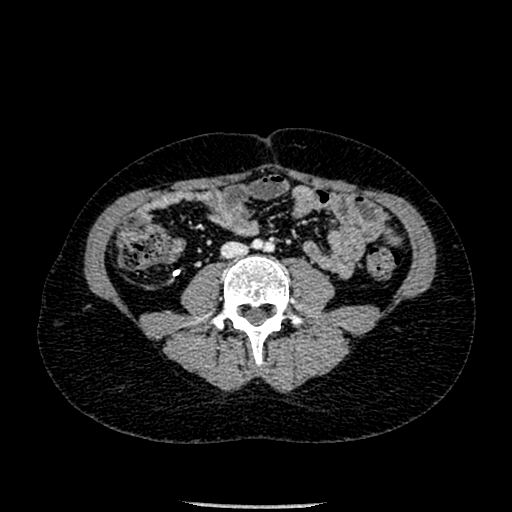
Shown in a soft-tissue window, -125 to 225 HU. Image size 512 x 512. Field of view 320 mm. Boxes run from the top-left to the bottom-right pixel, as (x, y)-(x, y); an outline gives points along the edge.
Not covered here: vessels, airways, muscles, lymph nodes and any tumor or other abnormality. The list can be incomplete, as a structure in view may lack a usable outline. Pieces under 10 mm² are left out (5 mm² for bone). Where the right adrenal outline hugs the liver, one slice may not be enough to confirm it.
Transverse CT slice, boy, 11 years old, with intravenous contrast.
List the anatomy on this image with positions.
Large bowel: outline (133, 213) (151, 217) (164, 228) (185, 240) (183, 250) (175, 261) (152, 270) (127, 270) (120, 265) (115, 246) (116, 232) (122, 219); (366, 245)-(399, 280). The small bowel is at outline (268, 173) (282, 177) (290, 187) (309, 185) (356, 194) (377, 203) (387, 213) (391, 227) (399, 236) (399, 243) (393, 246) (380, 239) (370, 242) (353, 273) (345, 278) (319, 266) (302, 249) (302, 244) (309, 238) (323, 251) (329, 251) (326, 234) (335, 222) (330, 212) (313, 209) (304, 217) (291, 217) (293, 201) (289, 189) (278, 197) (250, 197) (246, 201) (248, 210) (259, 225) (259, 232) (253, 236) (239, 235) (211, 220) (209, 205) (203, 201) (182, 201) (156, 209) (152, 214) (138, 211) (142, 204) (165, 194) (222, 188) (235, 183) (248, 184). The bone is at outline (255, 256) (276, 263) (288, 278) (288, 300) (280, 313) (280, 327) (270, 332) (262, 342) (260, 363) (256, 362) (251, 341) (245, 331) (234, 327) (229, 317) (223, 318) (222, 327) (218, 327) (212, 320) (226, 308) (222, 279) (224, 271) (240, 260) with a hole (261, 302) (275, 304) (278, 312) (260, 326) (253, 326) (236, 313) (236, 307) (242, 303) (256, 306); (292, 316)-(302, 326). The body surface (skin) is at outline (292, 127) (339, 134) (380, 150) (411, 172) (447, 213) (465, 249) (475, 293) (473, 340) (463, 370) (451, 389) (431, 409) (401, 427) (373, 437) (335, 443) (266, 439) (162, 443) (114, 431) (77, 410) (58, 390) (44, 367) (37, 343) (37, 323) (48, 272) (88, 199) (110, 177) (134, 160) (177, 140) (210, 132) (264, 134).